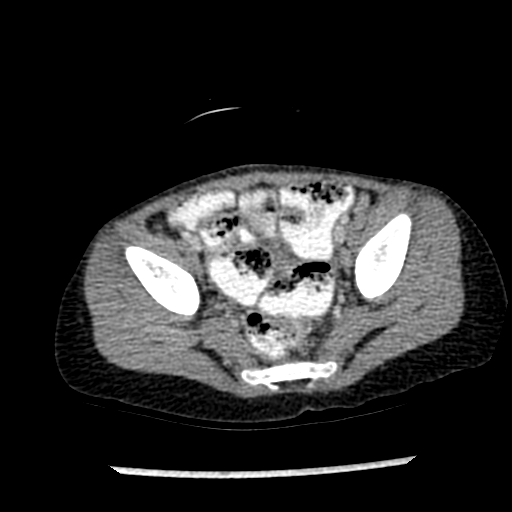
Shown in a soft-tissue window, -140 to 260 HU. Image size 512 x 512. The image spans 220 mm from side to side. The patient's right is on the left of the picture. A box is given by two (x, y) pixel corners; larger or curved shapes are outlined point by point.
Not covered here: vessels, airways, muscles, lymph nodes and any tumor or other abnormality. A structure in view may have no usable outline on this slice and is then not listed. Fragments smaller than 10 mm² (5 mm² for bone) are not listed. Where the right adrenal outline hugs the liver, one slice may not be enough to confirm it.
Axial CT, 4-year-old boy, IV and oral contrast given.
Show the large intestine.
Outline (323, 178) (340, 180) (355, 192) (351, 206) (337, 216) (331, 231) (335, 264) (331, 308) (327, 315) (315, 319) (306, 339) (288, 354) (267, 359) (249, 345) (242, 332) (242, 307) (212, 282) (207, 250) (201, 237) (187, 228) (175, 230) (167, 219) (168, 210) (199, 192) (284, 187); 37.2 cm².
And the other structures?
- Bones: outline (130, 246) (143, 248) (169, 260) (193, 278) (198, 291) (199, 302) (192, 314) (185, 315) (171, 311) (149, 293) (126, 258) (126, 249); outline (302, 362) (310, 362) (315, 364) (334, 362) (336, 367) (334, 371) (326, 377) (303, 377) (272, 381) (270, 383) (273, 386) (276, 386) (275, 389) (272, 389) (264, 383) (251, 384) (242, 377) (242, 372) (244, 370) (264, 370) (274, 366); outline (400, 214) (405, 214) (410, 220) (409, 238) (401, 269) (394, 282) (382, 294) (368, 298) (360, 291) (356, 283) (356, 258) (366, 243)
- Skin surface: outline (253, 163) (313, 165) (400, 178) (431, 186) (453, 199) (470, 216) (487, 241) (508, 293) (499, 332) (486, 359) (471, 369) (358, 407) (252, 424) (210, 422) (159, 413) (92, 397) (70, 386) (56, 362) (56, 319) (66, 285) (95, 233) (122, 210) (171, 186) (224, 168)